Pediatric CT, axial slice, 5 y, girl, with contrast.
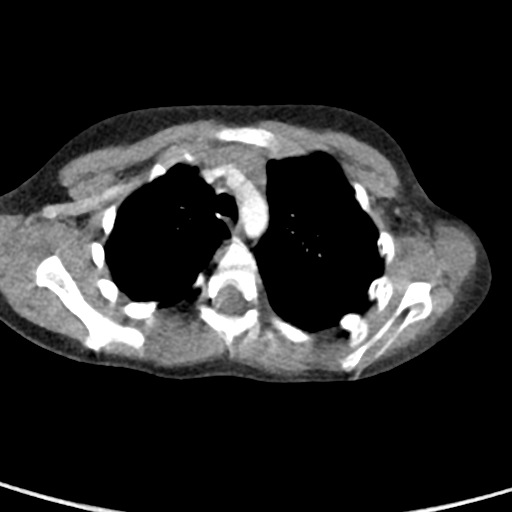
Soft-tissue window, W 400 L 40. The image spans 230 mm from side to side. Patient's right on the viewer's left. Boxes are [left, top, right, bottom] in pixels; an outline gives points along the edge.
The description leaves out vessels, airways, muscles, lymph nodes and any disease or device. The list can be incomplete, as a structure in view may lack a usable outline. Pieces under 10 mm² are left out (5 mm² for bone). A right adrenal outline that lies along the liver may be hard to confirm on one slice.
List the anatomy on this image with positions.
| Label | Position |
|---|---|
| Right lung | outline 176,165 194,170 215,196 226,194 234,205 226,201 221,206 222,213 214,212 227,231 188,291 176,301 163,305 155,299 134,299 118,285 106,260 106,245 124,203 |
| Left lung | outline 318,154 324,154 333,161 352,190 359,209 373,227 377,236 377,259 373,278 351,310 331,325 310,329 273,307 258,265 256,248 270,232 269,165 291,160 305,162 |
| Thymus | outline 232,144 244,146 263,158 265,163 264,189 260,189 235,164 229,163 210,169 206,169 204,167 205,155 208,151 214,148 |
| Esophagus | [233, 226, 245, 238] |
| Bone | outline 52,256 59,259 84,301 115,324 138,331 143,337 141,345 135,347 123,341 112,340 96,349 90,347 86,343 89,331 82,320 64,304 56,293 47,286 39,285 36,282 36,270 44,260; [92, 243, 103, 267]; [98, 279, 117, 301]; [102, 207, 115, 232]; [124, 303, 154, 318]; [152, 165, 163, 176]; outline 203,308 208,308 226,318 241,318 248,311 254,310 257,314 256,320 250,327 247,327 234,335 228,342 225,338 225,334 222,331 218,331 212,327 203,318; outline 236,239 244,246 254,263 255,267 253,270 253,276 255,283 255,296 251,299 247,299 234,281 227,281 219,288 216,294 211,297 208,294 208,285 211,279 224,269 221,267 220,263; outline 243,129 263,130 271,135 265,145 258,145 255,143 249,143 238,139 223,139 219,135 221,132 225,130; [277, 322, 306, 341]; [342, 315, 366, 343]; [343, 346, 366, 367]; [355, 184, 367, 208]; [370, 278, 391, 309]; [375, 320, 391, 338]; [379, 233, 393, 259]; outline 415,282 423,282 429,285 431,309 426,316 416,319 408,323 404,327 400,328 412,310 416,310 419,314 424,308 424,304 422,302 417,302 408,305 399,312 397,312 408,286 |
| Body surface (skin) | outline 285,103 337,106 375,122 398,144 425,191 464,220 479,236 489,259 489,288 474,314 450,336 413,361 368,379 272,384 226,378 172,380 92,365 51,352 1,324 1,192 28,178 76,134 115,114 164,105 |